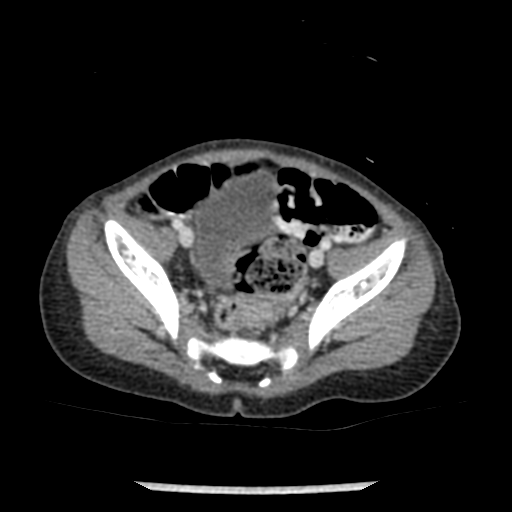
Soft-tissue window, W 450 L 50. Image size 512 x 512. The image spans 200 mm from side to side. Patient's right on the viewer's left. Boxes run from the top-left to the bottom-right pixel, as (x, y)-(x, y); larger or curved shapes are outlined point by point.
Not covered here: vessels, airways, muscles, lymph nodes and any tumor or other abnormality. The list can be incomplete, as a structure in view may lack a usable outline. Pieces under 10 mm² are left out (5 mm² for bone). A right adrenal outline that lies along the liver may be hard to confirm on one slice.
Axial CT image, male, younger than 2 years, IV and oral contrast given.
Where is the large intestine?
Outline (240, 159) (257, 160) (265, 164) (261, 168) (228, 180) (198, 203) (189, 217) (176, 216) (166, 220) (151, 220) (141, 217) (134, 208) (137, 195) (171, 166) (186, 161) (224, 162); outline (282, 166) (298, 167) (349, 184) (375, 206) (379, 221) (375, 230) (358, 242) (342, 243) (324, 236) (307, 254) (307, 276) (302, 287) (289, 305) (273, 316) (272, 308) (265, 299) (235, 291) (231, 274) (235, 256) (241, 247) (276, 235) (280, 230) (274, 215) (274, 202) (278, 189) (275, 172).
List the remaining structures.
Urinary bladder: outline (260, 171) (268, 172) (275, 180) (271, 215) (278, 230) (239, 246) (231, 260) (227, 284) (212, 284) (201, 276) (198, 269) (196, 212) (206, 200) (234, 180)
Rectum: (214, 295)-(269, 331)
Bones: outline (109, 220) (117, 222) (164, 271) (178, 304) (178, 330) (175, 338) (164, 327) (164, 323) (153, 306) (124, 275) (113, 258) (105, 233) (105, 224); (187, 338)-(274, 364); (278, 347)-(297, 369); outline (400, 240) (404, 240) (403, 255) (387, 285) (343, 318) (311, 349) (308, 342) (311, 319) (330, 288) (339, 280) (374, 260) (392, 243)
Skin surface: outline (232, 138) (286, 144) (338, 162) (397, 200) (428, 229) (443, 257) (457, 301) (460, 324) (451, 354) (422, 388) (394, 401) (333, 401) (279, 419) (215, 417) (105, 387) (79, 375) (58, 357) (48, 341) (41, 319) (40, 281) (50, 248) (70, 212) (85, 198) (110, 184) (196, 145)